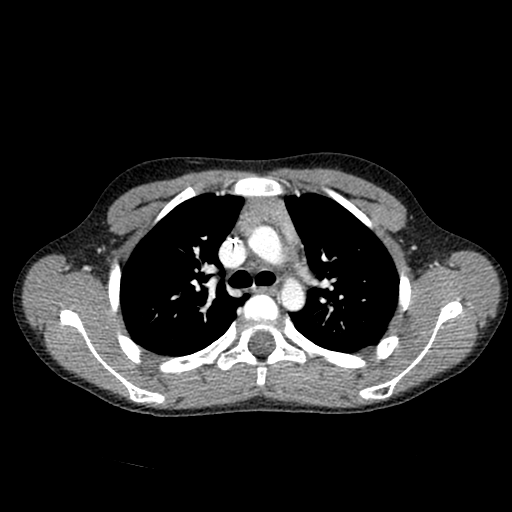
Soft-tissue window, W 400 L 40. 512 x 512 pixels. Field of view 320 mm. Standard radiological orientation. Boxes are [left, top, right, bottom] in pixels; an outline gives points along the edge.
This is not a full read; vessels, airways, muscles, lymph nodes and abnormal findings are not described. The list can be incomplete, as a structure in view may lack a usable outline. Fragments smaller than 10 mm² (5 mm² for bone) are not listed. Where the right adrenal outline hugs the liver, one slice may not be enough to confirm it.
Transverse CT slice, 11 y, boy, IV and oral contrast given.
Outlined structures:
Right lung: outline 203,194 217,198 236,196 242,199 242,203 233,225 217,248 218,264 202,260 198,242 191,247 192,256 199,263 193,272 206,279 194,277 188,282 197,294 206,292 205,301 196,306 197,311 205,324 221,282 230,297 242,301 235,307 235,316 227,328 206,345 190,353 159,353 141,345 130,333 120,297 122,276 142,240 177,206 with a hole 178,291 183,295 171,302 169,297; [230, 277, 244, 287]
Thymus: outline 254,196 277,198 282,202 295,231 297,243 295,251 290,240 277,227 268,222 257,224 247,235 243,236 239,232 237,225 239,217 246,201 250,197
Spinal canal: outline 259,333 268,334 274,343 273,348 265,355 256,355 252,351 250,346 252,338
Esophagus: [265, 286, 279, 296]
Left lung: outline 305,194 323,196 346,210 380,242 391,259 397,275 397,298 383,332 373,343 351,350 330,348 307,337 294,323 292,316 304,309 310,292 313,289 332,292 339,277 323,276 310,266 306,247 286,206 288,197 299,198 with a hole 322,245 328,256 336,255 338,258 331,263 322,262 319,259 with a hole 320,294 335,305 324,326 321,323 327,311 316,299
Skeleton: outline 66,309 72,311 78,316 86,335 96,353 108,366 132,385 149,392 157,393 163,396 163,400 161,402 133,400 130,397 130,393 125,385 108,370 93,354 82,333 76,327 61,323 60,314 63,310; outline 116,266 119,268 120,276 118,303 115,310 113,310 110,303 108,290 110,276; outline 119,335 125,336 130,339 138,348 138,362 132,361 123,351 118,339; outline 188,187 190,187 193,190 194,195 179,202 158,219 157,218 164,207; outline 234,322 234,338 210,363 204,362 194,368 180,372 165,372 161,369 162,364 171,359 182,356 188,356 206,348 224,335; outline 258,324 264,324 276,329 288,344 303,352 305,360 303,362 299,362 283,359 273,363 268,363 269,355 276,348 275,339 273,334 268,329 258,328 250,334 247,341 247,349 255,358 256,362 251,364 244,361 238,361 227,369 222,369 219,367 218,360 222,354 229,352 239,343 243,331; outline 254,177 273,180 279,185 280,192 273,195 245,195 235,192 235,186 240,180; outline 259,295 269,297 275,304 277,308 277,315 274,319 258,320 251,317 247,318 245,316 244,307 246,303 251,298; [257, 367, 265, 384]; outline 287,318 293,327 301,335 315,345 329,351 356,356 361,359 364,362 364,364 360,367 345,368 329,361 323,355 318,353 310,354 291,338 288,337 284,332 286,325 285,321; outline 328,191 331,191 341,196 355,206 365,215 371,224 367,225 363,222 351,211 337,201; outline 452,301 459,302 462,307 461,312 455,317 447,319 441,323 427,351 419,361 395,383 391,393 385,397 379,398 363,397 360,394 362,390 380,384 384,384 390,381 404,371 417,358 428,344 434,332 434,328 436,326 441,309; outline 391,336 395,336 397,338 396,346 388,356 385,358 379,358 377,353 378,345 382,340; outline 402,276 407,278 410,286 410,300 408,306 405,309 403,308 400,299 400,279
Outer skin contour: outline 314,152 349,154 386,169 407,187 436,224 478,245 498,263 510,284 510,296 490,340 463,370 405,402 372,411 334,414 239,411 161,417 129,411 104,401 58,375 30,346 18,325 13,307 14,287 20,272 40,249 76,227 122,172 141,162 167,157 261,160